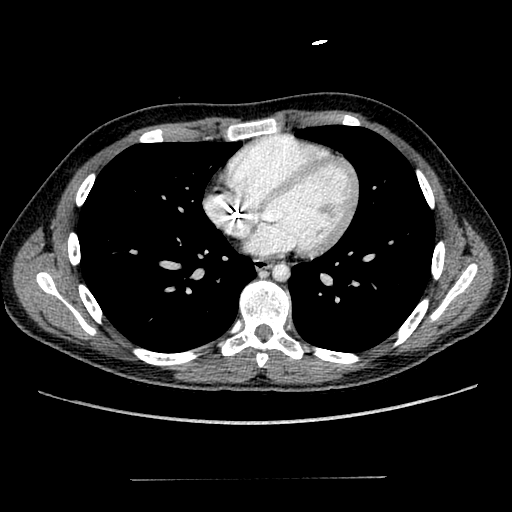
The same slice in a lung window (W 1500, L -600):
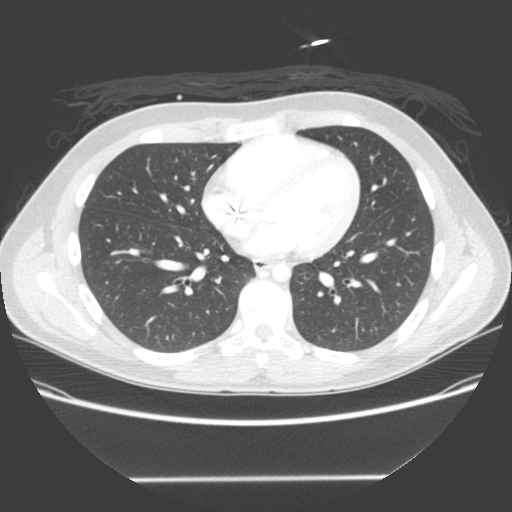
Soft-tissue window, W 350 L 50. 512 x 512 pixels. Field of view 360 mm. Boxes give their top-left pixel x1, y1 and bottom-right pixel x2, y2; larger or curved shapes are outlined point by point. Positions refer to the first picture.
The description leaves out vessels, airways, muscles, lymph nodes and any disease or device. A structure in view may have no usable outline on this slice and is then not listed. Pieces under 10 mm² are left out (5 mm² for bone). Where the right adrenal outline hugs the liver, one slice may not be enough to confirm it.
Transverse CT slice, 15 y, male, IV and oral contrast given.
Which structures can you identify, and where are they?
Spinal canal: x1=255 y1=324 x2=272 y2=342. The right lung is at outline [168, 142, 239, 144, 206, 183, 201, 208, 235, 252, 253, 263, 255, 271, 254, 277, 239, 292, 237, 311, 230, 325, 214, 339, 183, 351, 148, 349, 129, 339, 113, 324, 84, 278, 78, 238, 80, 214, 101, 171, 131, 146] with a hole [131, 248, 139, 253, 136, 256, 129, 254, 126, 251] with a hole [205, 249, 209, 253, 200, 260, 196, 254] with a hole [160, 259, 179, 261, 184, 267, 175, 271, 165, 270, 156, 263] with a hole [199, 266, 206, 269, 205, 275, 198, 281, 190, 280, 188, 276] with a hole [168, 285, 175, 285, 177, 289, 167, 294, 163, 289] with a hole [187, 285, 192, 289, 189, 295, 184, 291]. Left lung: outline [321, 126, 357, 126, 386, 140, 411, 167, 433, 220, 429, 276, 417, 302, 393, 332, 378, 343, 357, 351, 337, 351, 307, 341, 299, 333, 292, 316, 292, 269, 319, 258, 339, 241, 352, 222, 360, 199, 358, 173, 347, 157, 329, 145, 298, 134, 300, 130] with a hole [372, 251, 376, 257, 371, 262, 362, 262, 361, 257] with a hole [321, 271, 333, 277, 332, 288, 319, 281] with a hole [352, 278, 361, 284, 357, 288, 347, 285] with a hole [335, 295, 340, 297, 338, 304, 333, 301]. The heart is at outline [281, 132, 290, 132, 298, 139, 331, 148, 350, 163, 357, 177, 357, 202, 347, 227, 328, 249, 311, 259, 243, 253, 239, 251, 234, 237, 220, 230, 202, 205, 224, 165, 241, 147, 260, 136]. The esophagus is at x1=254 y1=258 x2=271 y2=269. Bones at outline [40, 272, 45, 272, 51, 277, 55, 288, 61, 296, 61, 298, 77, 311, 84, 321, 95, 330, 93, 334, 88, 333, 81, 326, 72, 311, 61, 299, 51, 293, 44, 291, 41, 288, 36, 280, 36, 276]; x1=67 y1=233 x2=79 y2=264; outline [92, 174, 94, 176, 93, 183, 85, 199, 79, 205, 76, 202, 77, 192, 85, 179]; outline [81, 285, 88, 290, 99, 306, 101, 311, 99, 322, 92, 317, 80, 297, 79, 287]; x1=135 y1=349 x2=194 y2=365; x1=140 y1=129 x2=162 y2=141; outline [264, 280, 275, 284, 287, 296, 289, 305, 282, 327, 285, 333, 299, 344, 303, 352, 299, 359, 294, 359, 276, 348, 253, 346, 247, 346, 231, 355, 222, 353, 222, 347, 226, 341, 245, 328, 240, 305, 244, 289, 250, 284] with a hole [260, 324, 269, 325, 273, 332, 273, 335, 264, 343, 253, 333, 255, 327]; x1=228 y1=119 x2=276 y2=139; x1=233 y1=321 x2=240 y2=331; x1=256 y1=353 x2=268 y2=366; x1=315 y1=348 x2=356 y2=364; x1=343 y1=115 x2=358 y2=125; outline [424, 300, 427, 301, 427, 308, 422, 318, 408, 337, 401, 343, 396, 344, 399, 338, 400, 328, 415, 308]; outline [418, 171, 423, 175, 432, 191, 434, 198, 434, 203, 432, 207, 426, 200, 420, 186, 418, 176, 416, 173]; outline [471, 264, 474, 264, 476, 266, 476, 271, 471, 281, 463, 291, 457, 294, 448, 303, 439, 316, 433, 320, 431, 317, 432, 314, 441, 305, 449, 291]; x1=432 y1=243 x2=444 y2=278. The skin surface is at outline [313, 92, 356, 94, 401, 112, 433, 140, 482, 204, 510, 252, 511, 272, 510, 290, 496, 313, 478, 331, 410, 371, 356, 389, 301, 395, 237, 391, 197, 393, 151, 387, 114, 377, 37, 341, 12, 320, 1, 296, 1, 238, 52, 171, 86, 135, 114, 118, 149, 106, 177, 102, 239, 104].